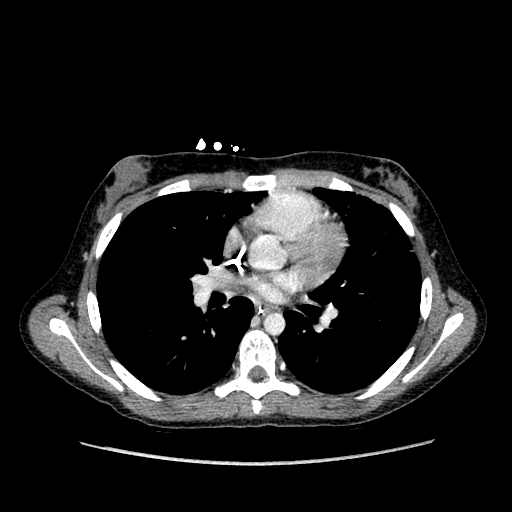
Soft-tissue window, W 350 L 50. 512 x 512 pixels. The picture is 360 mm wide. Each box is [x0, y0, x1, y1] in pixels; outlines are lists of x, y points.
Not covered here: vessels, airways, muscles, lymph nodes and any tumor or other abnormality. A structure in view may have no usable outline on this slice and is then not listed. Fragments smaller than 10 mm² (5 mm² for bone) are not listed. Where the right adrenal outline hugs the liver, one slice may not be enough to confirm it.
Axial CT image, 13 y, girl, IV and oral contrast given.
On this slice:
[{"structure": "spinal canal", "location": ["[249, 366, 265, 381]"]},
{"structure": "right lung", "location": ["outline 194,191 261,193 227,231 221,260 214,263 204,257 207,270 189,278 193,304 203,313 208,311 210,298 215,292 225,297 224,308 237,296 248,299 253,305 253,313 230,366 219,379 191,393 168,393 141,381 110,348 100,315 98,272 110,241 134,210 160,196"]},
{"structure": "left lung", "location": ["outline 316,188 351,192 385,208 406,236 410,246 408,250 419,265 421,280 417,322 403,350 371,382 337,393 321,391 298,378 278,347 286,328 284,314 287,311 306,317 302,307 317,307 317,320 311,324 317,334 331,330 332,321 340,312 331,301 322,303 310,296 333,276 352,248 342,217 345,215 319,197 314,192"]},
{"structure": "heart", "location": ["outline 284,190 307,192 332,208 345,228 345,249 335,271 314,288 288,297 257,295 240,287 228,274 223,262 224,243 230,228 247,210 266,196"]},
{"structure": "esophagus", "location": ["[255, 303, 269, 316]"]},
{"structure": "right breast", "location": ["outline 174,152 190,152 203,159 194,169 166,177 121,197 95,227 88,227 84,223 86,204 117,162 128,156"]},
{"structure": "left breast", "location": ["outline 327,152 343,152 394,160 403,167 426,195 431,206 429,217 426,219 420,218 387,189 331,166 323,158"]},
{"structure": "bones", "location": ["outline 53,318 60,319 66,324 73,339 84,356 96,369 114,379 122,387 121,390 116,388 92,369 74,344 67,337 64,335 54,333 50,329 49,322", "[87, 293, 100, 331]", "outline 117,214 119,214 120,216 117,228 102,252 97,256 95,250 100,234 109,221", "outline 113,361 122,366 158,399 153,400 146,398 132,390 123,382 115,372 111,364 111,362", "outline 184,180 188,181 188,190 174,191 161,195 159,194 160,190 166,186", "outline 254,330 263,332 273,345 275,353 273,362 274,375 276,379 280,382 293,384 299,391 297,394 290,394 282,390 266,392 257,399 262,406 257,413 254,412 252,405 252,401 256,399 247,392 235,389 222,397 215,392 217,388 239,377 240,346 245,335 with a hole 255,364 260,365 267,372 270,377 267,382 253,383 246,378 246,374", "[243, 175, 275, 190]", "[329, 178, 351, 189]", "outline 410,348 413,348 413,351 407,363 401,371 384,388 377,393 360,399 359,397 366,393 385,372", "outline 390,204 397,206 406,215 413,227 412,234 407,233 402,227 390,209", "outline 434,348 435,349 427,361 407,381 404,381 403,378 412,370 415,369 430,354", "[420, 279, 432, 317]", "outline 458,313 460,313 463,316 463,319 460,324 436,346 441,337 446,321"]},
{"structure": "skin surface", "location": ["outline 211,148 256,157 325,150 394,159 431,202 461,268 483,302 485,331 477,348 411,403 378,419 339,427 154,427 120,415 49,370 26,347 20,334 20,314 28,299 61,264 80,216 97,186 117,162 128,156 186,151 199,155"]}]